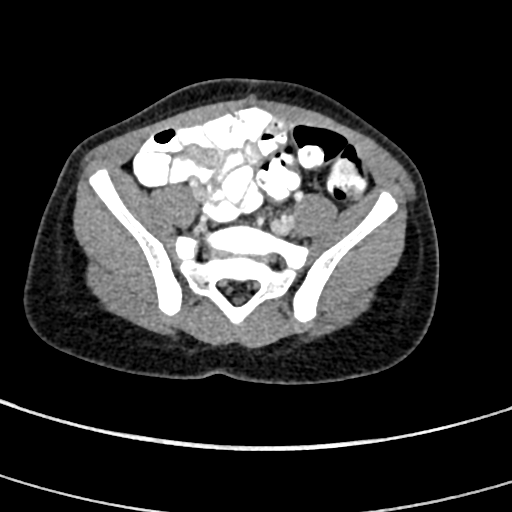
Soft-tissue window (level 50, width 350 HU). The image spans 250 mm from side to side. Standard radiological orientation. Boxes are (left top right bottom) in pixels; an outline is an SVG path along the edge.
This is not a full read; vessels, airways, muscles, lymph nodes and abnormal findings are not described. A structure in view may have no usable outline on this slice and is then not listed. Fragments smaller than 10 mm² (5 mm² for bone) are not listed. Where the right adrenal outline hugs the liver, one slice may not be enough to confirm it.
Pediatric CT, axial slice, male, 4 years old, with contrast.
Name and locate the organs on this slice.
| Organ or tissue | Where |
|---|---|
| Small intestine | outline M250 107L262 108L288 125L286 141L255 164L253 179L263 199L250 212L224 221L207 216L202 205L210 191L196 174L162 185H145L137 178L132 167L134 156L154 132L168 127L200 126Z |
| Large intestine | outline M295 124L332 129L351 141L367 171L365 193L359 201L344 205L329 196L327 182L332 167L330 163L304 167L300 185L283 203L273 202L261 190L256 182L257 164L288 142L289 130Z |
| Bones | outline M101 169L107 172L126 209L165 250L173 276L181 290L180 308L172 315L165 313L159 307L154 277L138 241L113 214L89 182V179Z; outline M238 226L260 230L308 251L305 261L295 271L281 295L261 301L241 321L234 323L211 298L195 292L190 286L180 268L183 260L176 251V241L179 237H187L196 242L191 258L196 264L242 257L262 263L276 273H282L287 268L286 259L276 251L241 254L217 249L209 242L211 234Z with a hole M221 278L256 279L261 287L247 303L234 307L215 288V283Z; outline M382 192H387L393 198L397 205L396 209L340 258L320 292L315 307V315L304 322L300 321L294 315L293 300L309 270L324 252L343 239L363 221Z |
| Skin surface | outline M215 78L280 80L322 92L387 136L417 168L436 231L439 286L435 311L426 334L399 363L372 375L315 385L254 383L223 376L173 380L124 373L82 361L53 348L31 328L23 306L28 260L40 218L70 154L91 135L164 96L190 84Z |